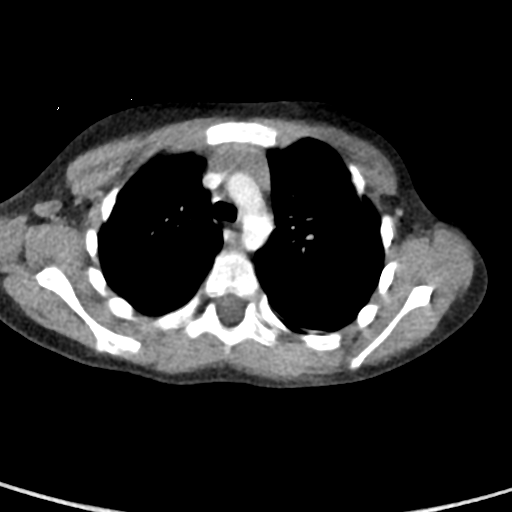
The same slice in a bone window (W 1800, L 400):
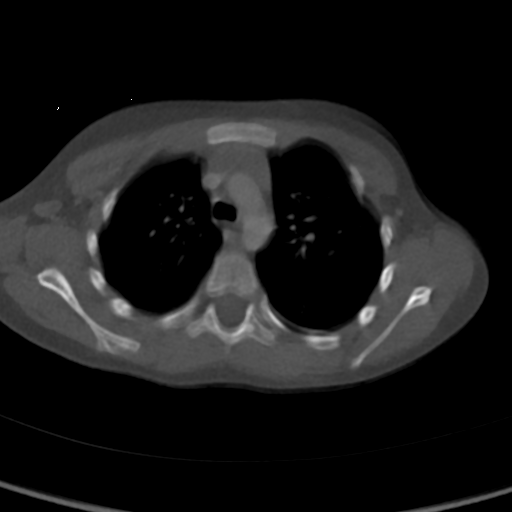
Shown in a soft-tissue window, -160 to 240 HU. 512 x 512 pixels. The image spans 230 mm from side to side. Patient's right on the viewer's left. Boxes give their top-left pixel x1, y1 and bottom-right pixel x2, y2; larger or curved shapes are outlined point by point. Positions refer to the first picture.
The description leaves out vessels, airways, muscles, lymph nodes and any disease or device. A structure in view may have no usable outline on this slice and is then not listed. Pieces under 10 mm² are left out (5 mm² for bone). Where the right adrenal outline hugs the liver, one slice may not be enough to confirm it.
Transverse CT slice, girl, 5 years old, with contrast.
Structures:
| Organ or tissue | Where |
|---|---|
| Right lung | outline [187, 155, 200, 161, 201, 186, 209, 196, 209, 213, 211, 221, 221, 232, 221, 245, 195, 291, 184, 303, 163, 313, 145, 312, 106, 280, 98, 237, 108, 223, 120, 193, 139, 172, 154, 161] |
| Thymus | outline [226, 144, 251, 146, 262, 152, 268, 169, 270, 188, 267, 191, 263, 191, 256, 180, 247, 172, 211, 172, 209, 170, 209, 160, 211, 156, 219, 147] |
| Esophagus | x1=227 y1=237 x2=244 y2=250 |
| Left lung | outline [308, 140, 325, 145, 336, 156, 347, 173, 357, 200, 379, 223, 383, 250, 381, 270, 367, 300, 352, 319, 334, 329, 303, 327, 284, 317, 270, 302, 256, 270, 256, 254, 268, 244, 277, 227, 269, 156, 281, 154] |
| Skeleton | outline [52, 267, 58, 269, 64, 275, 79, 304, 96, 323, 115, 334, 135, 340, 139, 343, 139, 348, 136, 351, 121, 350, 116, 353, 99, 349, 97, 346, 97, 339, 86, 321, 57, 293, 44, 287, 38, 282, 36, 276, 46, 268]; x1=86 y1=230 x2=96 y2=255; x1=89 y1=268 x2=105 y2=294; x1=102 y1=190 x2=116 y2=218; x1=109 y1=298 x2=131 y2=318; outline [263, 298, 265, 298, 271, 312, 283, 325, 283, 328, 280, 328, 261, 317, 258, 319, 265, 328, 272, 330, 274, 333, 273, 341, 269, 345, 250, 337, 228, 345, 209, 331, 203, 331, 192, 337, 186, 331, 187, 324, 183, 320, 175, 327, 168, 328, 163, 328, 157, 323, 161, 318, 184, 308, 196, 299, 197, 302, 189, 316, 190, 320, 194, 321, 200, 318, 206, 309, 212, 305, 219, 324, 226, 330, 232, 330, 243, 321, 246, 309, 251, 303, 258, 314, 261, 312, 260, 302]; x1=206 y1=123 x2=275 y2=145; x1=206 y1=254 x2=256 y2=295; x1=304 y1=334 x2=339 y2=350; x1=351 y1=167 x2=363 y2=189; outline [418, 286, 431, 287, 428, 302, 425, 305, 415, 307, 406, 312, 397, 321, 390, 332, 364, 357, 361, 362, 358, 365, 353, 366, 352, 361, 383, 332, 400, 312, 412, 290]; x1=358 y1=305 x2=376 y2=327; x1=379 y1=262 x2=396 y2=293; x1=381 y1=217 x2=392 y2=246 |
| Outer skin contour | outline [188, 100, 318, 100, 345, 106, 374, 122, 400, 154, 422, 195, 468, 234, 483, 259, 485, 291, 470, 318, 436, 347, 391, 372, 344, 385, 297, 390, 163, 384, 79, 363, 2, 325, 1, 199, 29, 183, 78, 134, 105, 116, 141, 104] |